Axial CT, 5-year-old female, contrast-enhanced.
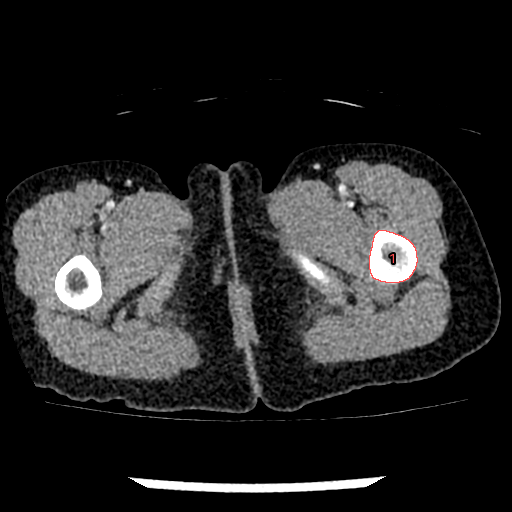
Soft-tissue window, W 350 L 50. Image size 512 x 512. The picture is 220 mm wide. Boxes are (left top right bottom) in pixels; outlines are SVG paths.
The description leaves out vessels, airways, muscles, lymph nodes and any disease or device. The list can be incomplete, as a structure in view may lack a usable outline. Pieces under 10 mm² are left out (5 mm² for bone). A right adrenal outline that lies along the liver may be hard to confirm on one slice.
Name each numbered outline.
1: left proximal femur
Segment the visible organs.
| Structure | Location |
|---|---|
| Left proximal femur | outline M378 230H386L401 235L408 239L415 247L417 262L409 278L399 282H385L372 277L369 269V255L374 234Z |
| Other bones | outline M76 256H84L89 260L96 269L101 283V294L99 298L91 305L82 309H76L64 303L59 298L55 287L56 276L59 270Z; (303 259 322 278) |
| Outer skin contour | outline M356 142L396 144L427 155L450 175L465 197L491 258L500 295L496 328L477 351L425 379L367 387L292 411L256 409L236 414L149 412L111 403L69 399L46 389L31 375L1 303L4 299L0 272L4 213L1 208L25 179L55 166L92 160L135 162L174 185L182 183L195 169L204 165L245 163L272 177L307 150Z |